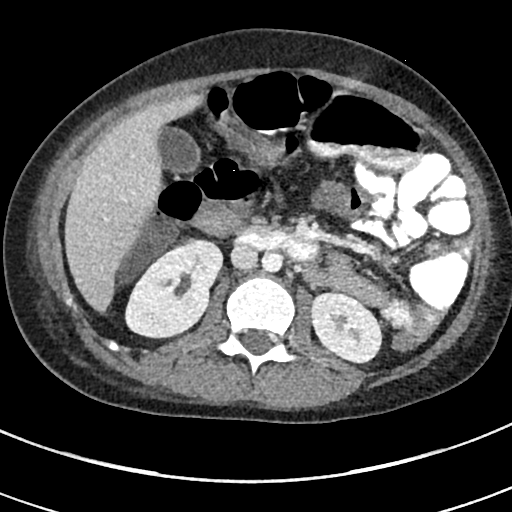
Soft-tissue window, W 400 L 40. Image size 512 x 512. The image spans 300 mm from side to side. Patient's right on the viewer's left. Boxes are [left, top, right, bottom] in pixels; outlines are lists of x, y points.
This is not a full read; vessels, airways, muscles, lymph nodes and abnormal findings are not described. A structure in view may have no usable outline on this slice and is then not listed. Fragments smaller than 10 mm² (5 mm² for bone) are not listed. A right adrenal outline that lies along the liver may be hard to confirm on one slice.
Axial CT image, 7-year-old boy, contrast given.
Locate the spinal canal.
Outline 250,329 259,329 266,332 269,335 271,344 268,349 264,352 253,353 247,350 243,345 242,337 244,333.
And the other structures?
Liver: outline 191,93 204,94 199,105 186,115 164,121 155,130 153,148 160,174 159,188 117,268 113,299 107,310 100,313 90,306 78,289 65,252 64,218 76,177 97,144 123,120 155,104
Large intestine: outline 215,84 227,88 233,112 242,125 269,138 279,138 292,132 300,140 302,150 292,162 280,168 270,169 255,164 263,182 246,217 227,204 210,205 147,264 128,289 123,289 117,282 118,271 161,188 174,178 191,175 215,156 247,159 227,145 206,121 206,97; outline 322,180 333,180 351,184 364,191 368,198 368,202 354,220 337,217 309,204 308,198 311,192; outline 401,330 408,330 417,337 421,344 417,350 412,353 404,355 396,353 391,349 391,341 393,336
Right kidney: outline 195,240 213,243 222,255 221,267 208,290 208,303 201,317 188,329 167,338 147,337 132,331 126,325 124,311 142,274 167,251
Gallbladder: outline 164,125 177,126 184,129 197,142 201,156 199,163 193,170 185,173 172,173 162,166 157,153 156,139 159,130
Small intestine: outline 217,204 228,207 240,221 240,225 238,228 232,234 224,238 216,238 204,235 192,226 193,222 201,214 210,207; outline 276,70 317,76 328,81 333,87 330,97 310,115 304,129 300,131 288,130 276,135 261,133 244,124 234,111 232,91 238,83; outline 270,174 272,174 279,183 287,205 285,209 278,207 275,202 271,190 271,183 269,177; outline 425,152 444,155 453,173 463,181 474,237 471,258 459,293 435,330 422,342 408,328 393,329 377,309 354,296 309,285 300,270 306,264 321,261 328,250 343,252 354,259 353,268 357,272 390,293 415,302 419,296 410,283 408,271 421,258 418,248 443,238 444,233 431,228 423,236 392,250 383,241 353,229 350,225 371,204 367,191 354,179 353,162 356,159 387,174 398,175 408,170
Duodenum: outline 251,225 273,226 317,240 322,244 322,257 317,261 297,263 283,253 255,249 232,242 235,235 242,228
Stomach: outline 338,90 357,92 379,100 419,127 424,141 418,158 401,172 390,173 353,155 330,160 311,157 304,144 308,124
Left kidney: outline 326,292 340,293 356,299 377,320 381,332 381,345 371,360 364,363 346,360 333,353 318,339 312,324 311,306 317,295
Bones: [110, 343, 116, 349]; outline 231,335 248,352 254,356 263,355 275,346 282,344 286,353 292,356 293,358 287,361 276,361 273,359 268,359 261,362 257,366 255,371 253,371 250,360 245,354 235,353 233,355 229,355 220,348 220,345 226,342; outline 255,278 271,280 285,290 291,298 293,315 282,334 256,327 232,330 227,313 228,300 239,286
Skin surface: outline 245,28 282,28 330,34 392,56 425,78 454,106 485,150 510,200 510,319 488,358 455,388 387,413 332,423 264,423 173,417 133,411 88,397 47,369 24,340 1,278 1,225 16,182 33,153 76,106 130,68 191,40